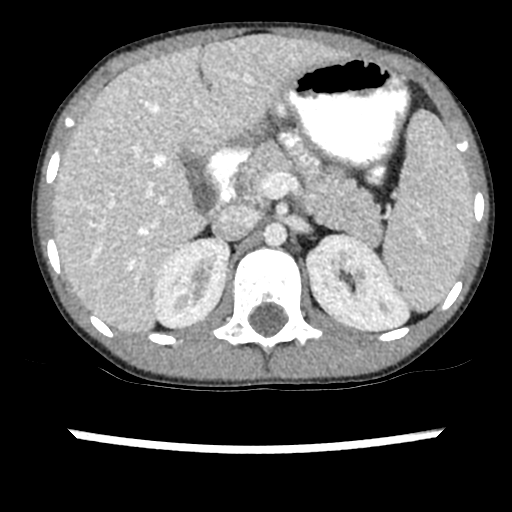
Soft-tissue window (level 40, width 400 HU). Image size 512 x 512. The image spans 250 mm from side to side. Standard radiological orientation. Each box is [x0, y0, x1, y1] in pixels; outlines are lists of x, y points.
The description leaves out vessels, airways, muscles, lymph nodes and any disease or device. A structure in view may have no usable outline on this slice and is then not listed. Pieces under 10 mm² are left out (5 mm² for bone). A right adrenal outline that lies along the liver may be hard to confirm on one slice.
Pediatric CT, axial slice, 8 y, boy, contrast-enhanced.
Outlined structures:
| Structure | Location |
|---|---|
| Liver | outline 258,34 313,40 352,56 326,59 297,72 279,89 258,128 219,143 208,156 185,147 176,152 185,174 191,207 206,223 196,235 170,252 157,269 149,292 154,317 151,329 130,332 100,319 70,286 54,229 56,177 77,125 101,92 129,68 200,44 |
| Right kidney | outline 201,239 221,240 229,249 223,292 210,313 197,323 183,328 166,327 157,319 152,306 155,281 171,255 |
| Gallbladder | outline 181,150 186,150 201,157 204,160 204,172 215,196 212,205 204,213 198,213 194,207 188,177 179,158 179,152 |
| Duodenum | outline 224,145 249,145 252,148 252,152 239,167 237,172 236,200 220,208 209,221 206,217 206,213 214,205 216,193 206,173 206,165 214,151 218,147 |
| Pancreas | outline 268,140 274,140 276,142 282,154 293,166 293,169 290,171 267,171 259,178 257,182 257,200 255,202 245,201 240,194 239,188 240,171 251,158 256,148; outline 326,164 332,164 343,170 375,200 383,226 381,239 375,247 342,229 328,227 318,222 307,209 302,198 304,183 306,180 316,179 |
| Stomach | [246, 124, 269, 143]; outline 357,57 369,58 396,73 407,86 410,100 405,125 390,157 365,169 348,167 322,157 310,148 291,122 273,115 279,93 297,75 322,62 |
| Spinal canal | [251, 302, 287, 337] |
| Small intestine | outline 284,126 290,126 295,129 303,139 307,148 321,160 319,172 315,177 299,179 294,173 296,168 283,152 276,137 276,133; [363, 165, 389, 185] |
| Left kidney | outline 333,234 351,236 376,252 409,306 410,315 405,323 392,329 365,331 334,319 319,305 311,290 306,257 323,238 |
| Spleen | outline 419,109 434,113 441,122 464,166 473,202 471,236 461,267 446,296 423,313 410,305 382,254 390,215 399,196 399,181 406,158 406,131 |
| Bones | [46, 152, 59, 182]; [47, 240, 60, 273]; [90, 316, 112, 337]; [149, 333, 175, 344]; outline 260,249 278,250 294,261 300,278 299,307 302,318 321,332 318,337 308,337 303,343 295,337 264,346 253,341 233,344 214,334 214,330 224,326 234,313 234,280 239,263 248,254 with a hole 262,300 281,305 288,315 287,323 268,338 255,332 247,321 250,310; [380, 328, 408, 340]; [442, 282, 461, 309]; [456, 141, 467, 151]; [474, 193, 484, 220] |
| Skin surface | outline 252,21 335,26 405,50 448,88 469,116 480,138 491,174 494,205 493,235 485,269 470,301 453,325 414,361 389,375 351,383 203,389 142,379 110,363 73,330 54,302 40,271 31,231 34,176 48,126 72,89 106,55 136,40 200,24 |